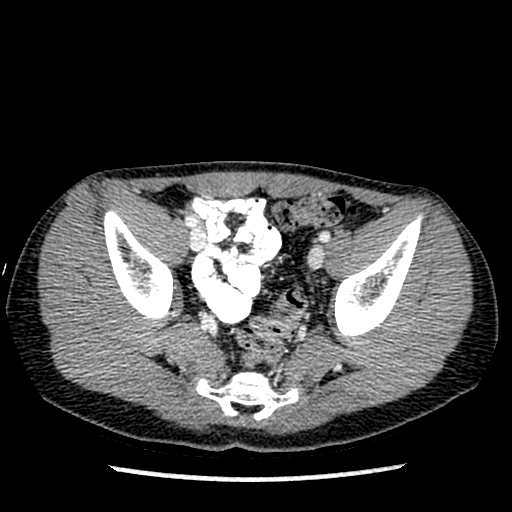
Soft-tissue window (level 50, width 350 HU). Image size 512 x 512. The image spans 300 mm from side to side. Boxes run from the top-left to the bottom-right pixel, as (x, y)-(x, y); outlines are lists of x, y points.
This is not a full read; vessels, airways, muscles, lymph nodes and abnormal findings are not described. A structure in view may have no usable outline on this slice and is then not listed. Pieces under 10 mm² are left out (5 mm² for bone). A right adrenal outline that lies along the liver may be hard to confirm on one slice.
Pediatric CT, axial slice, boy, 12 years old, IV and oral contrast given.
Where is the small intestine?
Outline (194, 197) (208, 200) (262, 198) (266, 201) (263, 216) (281, 238) (278, 251) (258, 269) (260, 288) (251, 300) (247, 317) (235, 323) (224, 322) (210, 309) (192, 279) (194, 260) (207, 242) (203, 220) (186, 208) with a hole (230, 212) (239, 212) (245, 218) (232, 240) (248, 243) (251, 250) (247, 254) (235, 244) (226, 251) (219, 247) (231, 232) (224, 224).
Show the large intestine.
Outline (297, 283) (303, 287) (307, 303) (303, 316) (276, 365) (272, 368) (260, 364) (248, 368) (240, 364) (238, 360) (242, 351) (234, 340) (234, 330) (245, 324) (251, 315) (263, 316) (283, 289); outline (333, 194) (341, 194) (348, 199) (344, 217) (333, 225) (321, 229) (307, 228) (284, 232) (278, 230) (270, 221) (269, 211) (278, 202) (289, 198).
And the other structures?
Bones: outline (109, 211) (114, 212) (138, 243) (165, 264) (170, 271) (172, 298) (167, 313) (160, 318) (149, 318) (139, 312) (128, 301) (117, 282) (105, 239) (104, 219); outline (246, 372) (260, 374) (267, 380) (269, 388) (279, 396) (295, 388) (298, 396) (297, 400) (277, 407) (265, 418) (256, 419) (254, 415) (264, 408) (263, 404) (245, 404) (232, 400) (229, 404) (237, 413) (235, 415) (226, 415) (216, 400) (200, 394) (196, 389) (201, 379) (206, 380) (211, 388) (217, 390) (228, 385) (235, 375); outline (418, 217) (419, 233) (414, 252) (389, 313) (378, 325) (362, 334) (344, 335) (338, 328) (334, 309) (340, 284) (378, 259)
Skin surface: outline (212, 160) (264, 160) (318, 166) (376, 180) (420, 186) (439, 196) (474, 237) (489, 266) (495, 287) (497, 337) (473, 387) (437, 411) (380, 435) (336, 447) (280, 454) (239, 450) (206, 452) (136, 441) (86, 423) (51, 404) (37, 388) (22, 359) (6, 305) (12, 270) (34, 226) (63, 193) (95, 172)